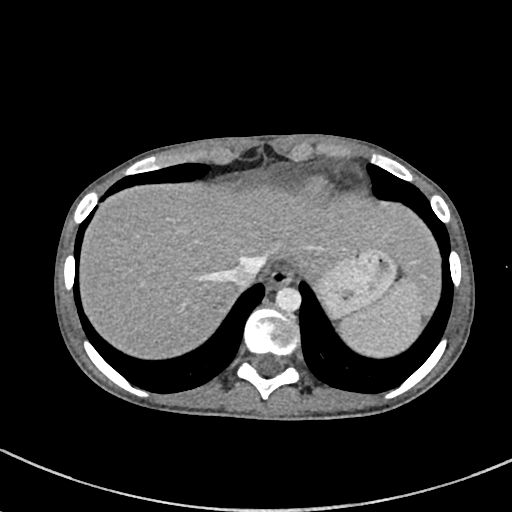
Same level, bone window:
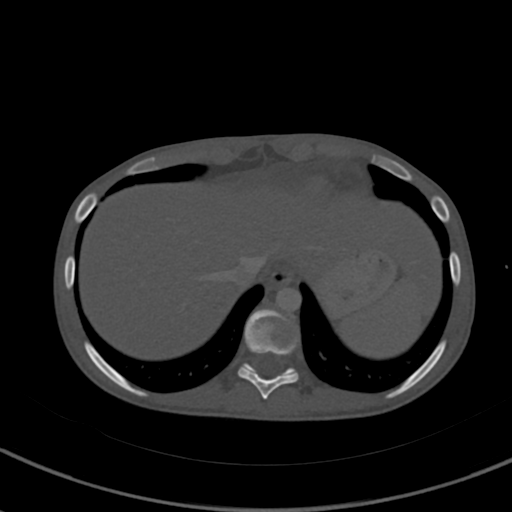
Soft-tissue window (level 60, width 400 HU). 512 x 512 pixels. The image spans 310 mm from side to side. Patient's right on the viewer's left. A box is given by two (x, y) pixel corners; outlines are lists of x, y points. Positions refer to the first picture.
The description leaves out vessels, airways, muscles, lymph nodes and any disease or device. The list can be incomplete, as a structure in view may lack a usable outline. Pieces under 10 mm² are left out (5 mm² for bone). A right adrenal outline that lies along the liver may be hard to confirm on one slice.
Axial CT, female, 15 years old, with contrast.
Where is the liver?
Outline (186, 182) (276, 186) (291, 190) (314, 206) (332, 210) (360, 208) (381, 202) (408, 208) (424, 223) (439, 254) (441, 288) (432, 312) (426, 316) (422, 288) (394, 256) (384, 247) (365, 245) (353, 249) (309, 279) (284, 261) (274, 263) (261, 279) (234, 298) (217, 327) (187, 351) (162, 359) (150, 359) (119, 349) (95, 328) (82, 303) (80, 262) (89, 224) (100, 206) (120, 191) (144, 185).
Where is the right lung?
At (75, 226)-(84, 255); outline (258, 284) (263, 288) (263, 296) (245, 318) (241, 338) (232, 359) (204, 383) (180, 391) (161, 393) (129, 381) (92, 344) (82, 326) (79, 313) (81, 310) (95, 333) (118, 352) (136, 360) (161, 362) (179, 358) (203, 346) (223, 324) (238, 299); outline (181, 164) (203, 165) (206, 167) (206, 171) (202, 175) (199, 175) (187, 181) (158, 181) (156, 183) (134, 183) (128, 187) (124, 187) (117, 191) (109, 192) (110, 189) (119, 180) (127, 176) (143, 174) (145, 172) (155, 172) (163, 168) (169, 168) (171, 166) (178, 166).
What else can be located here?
- Heart: outline (326, 159) (349, 160) (356, 163) (371, 188) (372, 201) (350, 207) (324, 206) (312, 203) (296, 190) (284, 185) (215, 179) (225, 174) (254, 170) (278, 162) (303, 164)
- Vertebral canal: (255, 354)-(281, 374)
- Esophagus: (270, 265)-(293, 288)
- Left lung: outline (370, 165) (408, 182) (426, 198) (447, 231) (447, 261) (453, 288) (449, 316) (433, 350) (399, 384) (375, 393) (341, 389) (319, 379) (304, 358) (300, 332) (301, 283) (309, 287) (341, 342) (354, 354) (371, 360) (387, 360) (406, 352) (422, 335) (438, 307) (442, 297) (444, 259) (438, 242) (427, 223) (411, 207) (374, 194) (374, 184) (368, 171)
- Stomach: outline (372, 246) (383, 249) (395, 260) (399, 272) (396, 279) (377, 300) (353, 313) (332, 320) (322, 306) (311, 284) (312, 281) (351, 252)
- Spleen: outline (403, 277) (411, 278) (422, 292) (423, 321) (418, 335) (404, 349) (392, 355) (373, 357) (356, 351) (340, 335) (340, 323) (381, 299)
- Bone: (64, 256)-(74, 289); outline (90, 193) (94, 193) (96, 195) (96, 203) (81, 221) (76, 222) (74, 219) (76, 208) (83, 198); outline (85, 342) (90, 344) (102, 359) (117, 372) (131, 387) (145, 392) (147, 395) (137, 395) (124, 389) (112, 381) (90, 359) (84, 347); outline (151, 157) (155, 158) (154, 164) (158, 166) (157, 168) (139, 171) (135, 173) (126, 173) (126, 171) (137, 162); outline (244, 363) (251, 366) (261, 378) (266, 380) (280, 375) (288, 368) (293, 368) (297, 373) (298, 378) (294, 382) (278, 386) (271, 391) (268, 396) (264, 399) (261, 396) (258, 389) (250, 381) (238, 375) (238, 370); outline (261, 309) (272, 309) (285, 318) (282, 319) (280, 317) (269, 316) (261, 318) (259, 321) (261, 323) (267, 321) (273, 324) (274, 328) (269, 334) (270, 339) (280, 347) (287, 346) (294, 339) (297, 340) (295, 342) (295, 346) (289, 353) (279, 355) (271, 351) (258, 353) (250, 350) (248, 347) (244, 336) (246, 324) (250, 316) (255, 311); outline (374, 155) (377, 157) (381, 156) (397, 162) (409, 172) (412, 178) (410, 180) (407, 180) (399, 177) (377, 163) (373, 162) (372, 157); outline (443, 340) (445, 340) (445, 347) (435, 365) (419, 381) (405, 391) (393, 397) (386, 397) (387, 394) (399, 388) (428, 359); (431, 196)-(449, 222); (449, 252)-(461, 285)
- Body surface (skin): outline (269, 134) (328, 134) (369, 142) (406, 162) (447, 196) (463, 228) (475, 290) (471, 326) (460, 355) (435, 384) (407, 403) (382, 413) (343, 419) (275, 421) (190, 415) (137, 405) (106, 391) (76, 363) (64, 342) (56, 316) (56, 254) (72, 205) (95, 181) (149, 150) (193, 140)